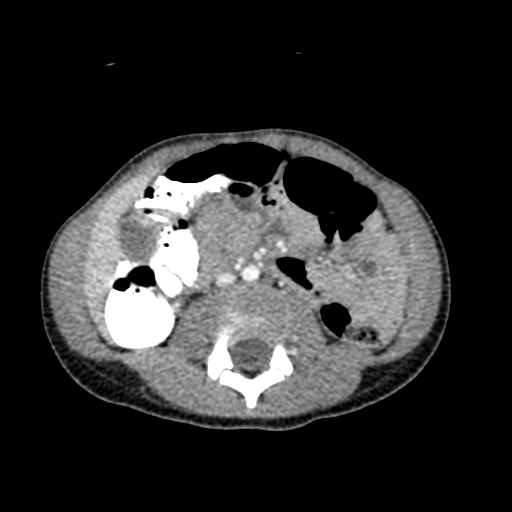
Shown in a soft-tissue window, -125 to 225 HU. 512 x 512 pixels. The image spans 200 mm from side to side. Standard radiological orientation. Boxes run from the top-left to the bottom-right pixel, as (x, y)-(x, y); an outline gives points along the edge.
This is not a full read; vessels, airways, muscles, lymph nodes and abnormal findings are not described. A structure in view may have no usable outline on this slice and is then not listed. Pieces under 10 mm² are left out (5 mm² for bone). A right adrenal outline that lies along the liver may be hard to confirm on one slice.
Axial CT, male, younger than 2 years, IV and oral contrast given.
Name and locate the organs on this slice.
Liver: outline (139, 175) (147, 176) (146, 182) (133, 203) (113, 225) (114, 238) (122, 256) (111, 275) (102, 307) (103, 322) (113, 345) (99, 333) (92, 320) (84, 292) (84, 267) (90, 234) (100, 210) (118, 187)
Large bowel: outline (246, 140) (269, 144) (289, 158) (309, 155) (344, 168) (355, 180) (375, 192) (378, 198) (376, 209) (363, 222) (341, 210) (325, 211) (316, 217) (302, 211) (284, 194) (278, 178) (261, 187) (231, 180) (224, 189) (208, 192) (190, 211) (189, 227) (199, 248) (199, 273) (191, 286) (185, 284) (169, 300) (175, 315) (171, 332) (161, 342) (147, 347) (131, 348) (118, 344) (104, 317) (116, 267) (121, 260) (152, 259) (161, 234) (153, 219) (132, 210) (142, 191) (158, 171) (178, 158) (221, 142) (232, 144); outline (337, 298) (356, 309) (373, 312) (389, 320) (396, 329) (394, 340) (385, 348) (360, 349) (353, 343) (340, 341) (331, 336) (318, 318) (316, 304)
Gallbladder: outline (130, 214) (140, 216) (157, 226) (155, 245) (153, 253) (149, 258) (130, 259) (126, 256) (120, 246) (117, 237) (117, 225) (120, 220)
Small bowel: outline (276, 181) (285, 199) (314, 219) (339, 212) (364, 224) (378, 209) (380, 211) (397, 238) (408, 272) (405, 304) (399, 323) (366, 307) (358, 308) (340, 296) (314, 302) (298, 294) (266, 266) (271, 256) (287, 250) (283, 239) (272, 244) (264, 243) (249, 258) (240, 255) (230, 270) (215, 274) (209, 291) (193, 294) (179, 311) (174, 309) (175, 299) (185, 287) (192, 288) (201, 274) (201, 248) (191, 227) (192, 211) (206, 196) (224, 192) (233, 182) (259, 191)
Bone: outline (225, 329) (228, 331) (226, 333) (228, 336) (226, 349) (232, 363) (229, 370) (231, 372) (237, 373) (249, 380) (261, 375) (270, 368) (273, 352) (278, 345) (284, 349) (291, 364) (291, 372) (288, 375) (285, 374) (280, 381) (273, 383) (261, 391) (253, 407) (248, 407) (245, 396) (240, 391) (228, 385) (221, 384) (218, 376) (213, 379) (208, 374) (209, 356) (214, 350) (220, 333)
Body surface (skin): outline (271, 130) (306, 132) (343, 147) (404, 186) (426, 209) (445, 249) (451, 288) (445, 329) (429, 361) (405, 386) (376, 403) (286, 430) (199, 427) (116, 405) (85, 390) (56, 357) (42, 320) (41, 273) (48, 246) (57, 230) (119, 167) (157, 142) (192, 134) (236, 136)